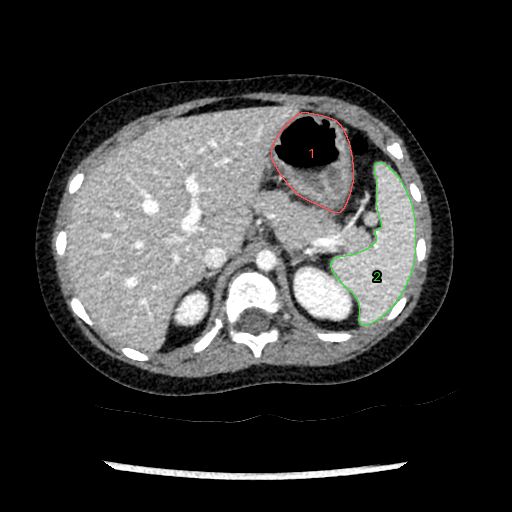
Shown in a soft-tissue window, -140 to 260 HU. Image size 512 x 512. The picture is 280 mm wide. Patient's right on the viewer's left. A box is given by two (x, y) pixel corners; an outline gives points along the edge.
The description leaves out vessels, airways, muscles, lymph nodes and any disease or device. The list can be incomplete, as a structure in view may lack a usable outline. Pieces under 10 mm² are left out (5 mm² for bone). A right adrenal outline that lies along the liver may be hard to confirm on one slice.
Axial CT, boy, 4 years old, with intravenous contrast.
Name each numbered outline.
1: stomach
2: spleen
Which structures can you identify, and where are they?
Spinal canal at outline (250, 308) (258, 308) (267, 316) (269, 324) (267, 328) (263, 331) (253, 333) (242, 326) (242, 316). Liver at outline (288, 105) (295, 106) (298, 111) (279, 128) (269, 146) (252, 205) (251, 224) (241, 245) (221, 266) (207, 269) (176, 300) (157, 350) (138, 349) (113, 339) (82, 303) (69, 267) (70, 215) (87, 177) (121, 148) (168, 120). The spleen is at outline (377, 162) (388, 166) (399, 177) (409, 196) (415, 221) (415, 253) (411, 274) (396, 302) (380, 318) (363, 325) (358, 320) (357, 299) (335, 276) (330, 263) (338, 256) (359, 252) (376, 240) (374, 232) (381, 226) (374, 174). Stomach at outline (301, 112) (336, 120) (349, 141) (353, 182) (347, 202) (340, 212) (330, 211) (298, 195) (272, 161) (274, 140) (282, 128). Pancreas: outline (262, 190) (282, 190) (294, 203) (299, 202) (314, 209) (328, 211) (341, 231) (352, 226) (363, 227) (369, 234) (371, 242) (357, 251) (347, 252) (341, 245) (327, 237) (296, 240) (255, 211) (256, 198). The large intestine is at outline (355, 136) (361, 136) (365, 138) (370, 143) (371, 146) (371, 152) (363, 162) (361, 167) (358, 162) (353, 158) (351, 151) (351, 143). The right adrenal gland is at (204, 269)-(220, 277). Right kidney at outline (195, 290) (200, 290) (207, 296) (208, 309) (204, 317) (194, 325) (176, 325) (173, 321) (173, 315) (177, 304) (185, 296). Left kidney: outline (302, 266) (311, 266) (327, 273) (337, 280) (348, 292) (351, 298) (352, 309) (347, 319) (342, 321) (318, 319) (298, 303) (294, 295) (293, 278) (295, 272). The skeleton is at (55, 231)-(66, 255); (69, 174)-(83, 193); (71, 298)-(92, 324); (122, 347)-(147, 360); outline (216, 319) (221, 321) (221, 326) (217, 330) (211, 341) (202, 350) (195, 351) (194, 346) (216, 325); outline (248, 272) (260, 274) (269, 280) (274, 287) (274, 301) (278, 306) (273, 312) (254, 305) (246, 307) (239, 313) (235, 320) (231, 322) (226, 312) (226, 302) (229, 296) (231, 284) (239, 275); outline (272, 330) (275, 330) (277, 332) (276, 339) (272, 342) (267, 342) (261, 349) (261, 352) (258, 357) (254, 355) (253, 351) (248, 345) (236, 342) (233, 339) (231, 333) (249, 333) (254, 336) (258, 336) (262, 333) (269, 333); (318, 333)-(350, 341); (387, 143)-(402, 159); (387, 297)-(405, 319); (409, 183)-(421, 201); (416, 239)-(426, 261). The outer skin contour is at outline (278, 74) (328, 76) (358, 84) (385, 101) (411, 131) (441, 182) (451, 217) (453, 261) (443, 302) (424, 331) (401, 355) (383, 368) (352, 381) (321, 385) (268, 383) (199, 395) (159, 395) (110, 379) (85, 361) (60, 333) (46, 308) (38, 281) (36, 225) (46, 189) (65, 147) (94, 111) (132, 90) (166, 82).